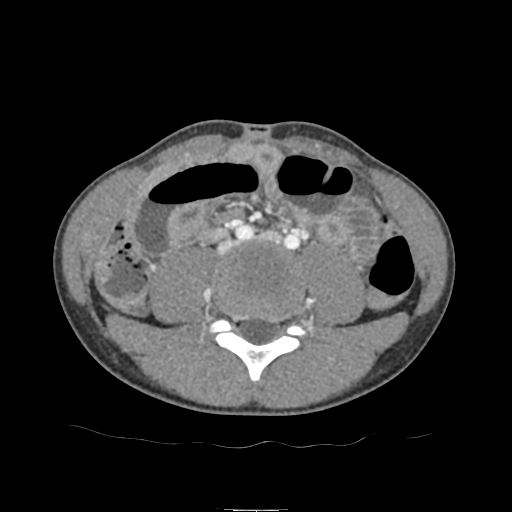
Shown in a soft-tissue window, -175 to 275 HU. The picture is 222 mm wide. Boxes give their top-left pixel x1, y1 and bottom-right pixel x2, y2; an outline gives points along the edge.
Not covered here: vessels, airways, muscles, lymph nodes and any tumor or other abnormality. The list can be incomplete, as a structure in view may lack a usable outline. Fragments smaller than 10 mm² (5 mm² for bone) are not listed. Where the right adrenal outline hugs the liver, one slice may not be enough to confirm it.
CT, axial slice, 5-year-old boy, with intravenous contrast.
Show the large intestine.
Outline [121, 215, 127, 215, 133, 223, 133, 235, 151, 268, 148, 311, 142, 316, 132, 315, 114, 306, 103, 295, 93, 276, 94, 265, 102, 243]; outline [383, 212, 392, 219, 409, 244, 415, 265, 415, 278, 411, 289, 402, 300, 385, 309, 373, 309, 367, 303, 366, 273, 381, 244, 379, 217]; 13.6 cm².
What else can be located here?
Small intestine: outline [241, 142, 263, 142, 283, 154, 304, 154, 350, 169, 378, 213, 379, 240, 365, 270, 362, 271, 337, 246, 314, 239, 308, 229, 297, 226, 291, 214, 262, 191, 248, 196, 230, 196, 213, 210, 215, 218, 228, 210, 243, 208, 245, 217, 221, 224, 230, 233, 227, 237, 175, 247, 157, 257, 144, 251, 136, 237, 134, 221, 125, 209, 145, 178, 171, 162]; 34.3 cm²
Bones: outline [219, 320, 224, 320, 230, 325, 230, 332, 254, 345, 268, 344, 284, 335, 295, 338, 299, 343, 291, 351, 276, 356, 263, 368, 259, 378, 253, 380, 250, 377, 248, 368, 243, 360, 237, 354, 221, 346, 217, 342, 216, 336, 219, 332, 212, 331, 211, 326]; x1=287 y1=326 x2=304 y2=335
Skin surface: outline [208, 120, 247, 123, 300, 121, 329, 128, 407, 177, 436, 206, 453, 245, 451, 293, 445, 311, 425, 346, 392, 379, 355, 399, 309, 413, 277, 416, 207, 413, 168, 403, 128, 385, 105, 369, 81, 343, 64, 313, 54, 280, 54, 245, 66, 212, 81, 192, 106, 171, 169, 134]